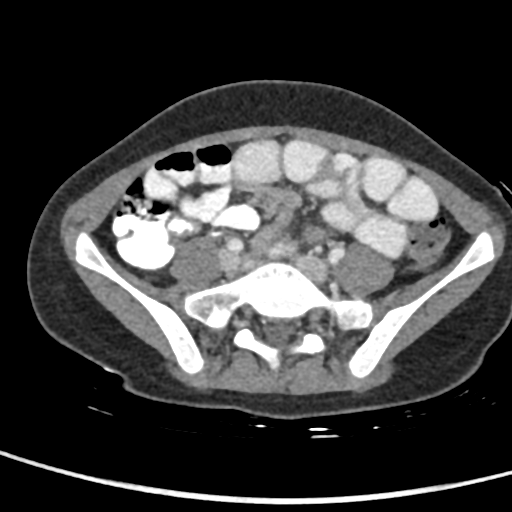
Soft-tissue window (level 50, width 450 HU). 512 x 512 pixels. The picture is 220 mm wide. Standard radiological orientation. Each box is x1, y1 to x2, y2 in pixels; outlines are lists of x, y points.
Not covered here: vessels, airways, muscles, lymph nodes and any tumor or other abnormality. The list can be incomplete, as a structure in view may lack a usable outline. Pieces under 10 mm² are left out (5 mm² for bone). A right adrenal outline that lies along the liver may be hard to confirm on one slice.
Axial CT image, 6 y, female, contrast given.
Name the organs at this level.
Small intestine and large intestine.
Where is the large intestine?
Outline [138, 175, 142, 177, 145, 191, 150, 196, 174, 205, 165, 222, 165, 228, 169, 234, 167, 242, 175, 247, 175, 253, 166, 264, 157, 269, 139, 268, 124, 260, 117, 250, 117, 238, 112, 229, 116, 204, 130, 181]; outline [441, 214, 444, 215, 448, 221, 451, 236, 433, 269, 428, 272, 418, 272, 406, 269, 404, 267, 410, 262, 405, 249, 409, 228]; about 11.3 cm² on this slice.
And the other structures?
Small intestine: outline [262, 138, 270, 138, 280, 144, 291, 139, 303, 140, 322, 145, 332, 153, 346, 152, 360, 160, 369, 157, 394, 160, 430, 187, 437, 201, 437, 212, 407, 226, 402, 251, 395, 259, 378, 253, 345, 231, 315, 244, 301, 245, 296, 253, 282, 259, 248, 258, 248, 242, 254, 235, 248, 230, 204, 223, 195, 235, 173, 238, 168, 221, 177, 206, 148, 192, 145, 182, 148, 168, 158, 159, 179, 150, 215, 142, 224, 142, 234, 150, 248, 141]; about 45.4 cm² on this slice
Skeleton: outline [81, 233, 87, 235, 105, 261, 120, 277, 143, 294, 171, 309, 177, 315, 187, 329, 203, 360, 202, 367, 198, 371, 189, 373, 182, 368, 162, 329, 139, 300, 114, 280, 76, 260, 76, 241]; outline [270, 263, 297, 269, 329, 300, 358, 299, 368, 304, 372, 313, 368, 325, 349, 329, 335, 315, 316, 306, 297, 316, 275, 317, 264, 315, 244, 302, 231, 311, 221, 327, 212, 327, 186, 312, 185, 299, 189, 295, 228, 284]; outline [243, 329, 249, 330, 256, 341, 277, 351, 276, 366, 273, 367, 268, 360, 257, 352, 248, 348, 241, 347, 235, 343, 234, 338, 236, 334]; x1=294 y1=334 x2=323 y2=353; outline [482, 232, 487, 233, 491, 238, 494, 255, 492, 259, 452, 279, 428, 297, 397, 331, 374, 367, 363, 377, 354, 375, 349, 367, 349, 362, 369, 337, 375, 325, 390, 310, 411, 303, 442, 280, 461, 261]
Outer skin contour: outline [260, 79, 328, 84, 374, 100, 412, 123, 510, 196, 510, 331, 496, 342, 478, 370, 465, 383, 405, 409, 318, 420, 261, 420, 230, 411, 172, 406, 139, 397, 98, 366, 59, 344, 43, 328, 30, 300, 27, 259, 38, 219, 56, 190, 89, 161, 172, 104, 223, 84]